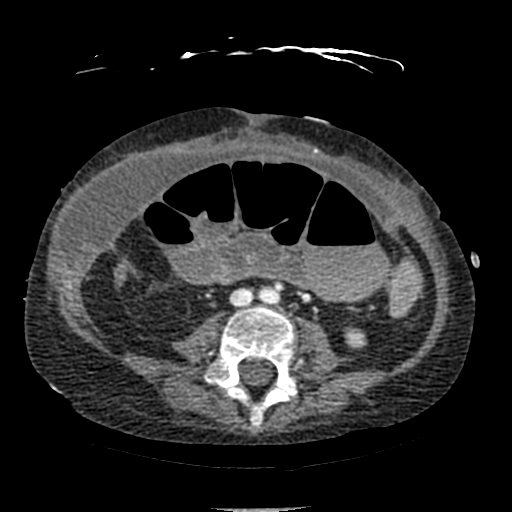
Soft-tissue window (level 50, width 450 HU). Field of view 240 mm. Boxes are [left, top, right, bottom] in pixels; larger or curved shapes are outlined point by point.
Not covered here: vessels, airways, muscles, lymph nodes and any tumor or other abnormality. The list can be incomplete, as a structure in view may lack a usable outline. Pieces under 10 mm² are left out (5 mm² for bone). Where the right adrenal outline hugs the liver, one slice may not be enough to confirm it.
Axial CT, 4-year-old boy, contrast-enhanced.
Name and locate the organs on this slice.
Small intestine: outline 230,159 300,162 345,184 363,202 373,220 378,240 390,264 386,280 364,299 346,304 332,302 296,285 266,278 246,278 224,284 196,284 183,280 146,229 142,212 180,177 214,162; about 56.7 cm² on this slice. The left kidney is at [345, 328, 366, 349]. The large intestine is at outline 404,256 410,257 416,264 421,276 421,288 417,301 412,309 406,314 394,318 388,311 386,286 393,267; about 3.7 cm² on this slice. Skeleton at outline 254,308 266,308 284,317 291,325 292,341 295,344 287,361 287,373 294,383 295,393 287,400 275,402 263,409 258,425 254,425 250,418 252,408 262,406 267,395 277,386 278,369 270,359 247,355 237,363 239,378 235,386 245,394 244,400 231,396 225,387 206,379 211,364 220,356 222,337 230,320 236,314. Outer skin contour at outline 213,107 306,116 339,126 387,152 430,195 462,246 475,295 474,322 465,360 452,385 431,406 399,423 305,443 173,443 129,435 86,418 36,370 25,341 26,286 40,234 66,184 93,155 124,134 173,114.